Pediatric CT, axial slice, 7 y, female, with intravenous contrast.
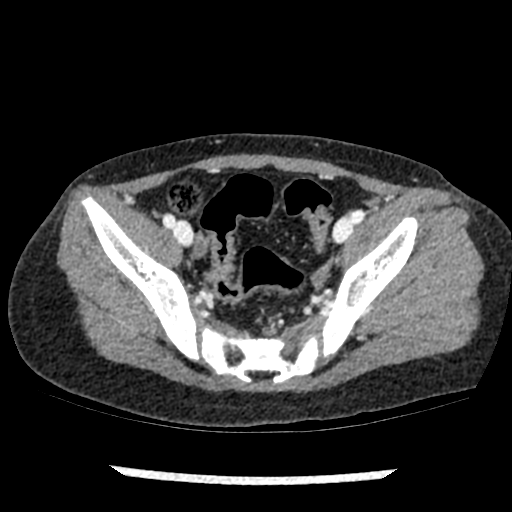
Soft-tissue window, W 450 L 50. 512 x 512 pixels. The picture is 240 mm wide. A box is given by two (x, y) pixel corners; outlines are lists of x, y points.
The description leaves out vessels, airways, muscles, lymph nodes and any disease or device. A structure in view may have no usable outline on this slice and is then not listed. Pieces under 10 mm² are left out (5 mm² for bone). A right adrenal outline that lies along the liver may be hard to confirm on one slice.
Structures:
| Organ or tissue | Where |
|---|---|
| Large intestine | outline (239, 171) (269, 178) (276, 189) (276, 200) (267, 221) (245, 218) (237, 221) (238, 227) (232, 236) (235, 270) (231, 283) (236, 281) (242, 253) (255, 243) (263, 243) (289, 257) (306, 272) (307, 282) (298, 293) (261, 290) (238, 302) (218, 298) (206, 277) (211, 266) (211, 242) (197, 223) (202, 206) (190, 216) (178, 215) (168, 206) (166, 192) (175, 181) (195, 182) (201, 189) (203, 205) (229, 175); outline (296, 177) (308, 177) (316, 180) (333, 196) (333, 205) (330, 208) (333, 220) (327, 227) (326, 249) (321, 254) (316, 253) (314, 249) (306, 217) (304, 215) (288, 217) (282, 206) (281, 190) (285, 184) |
| Bones | outline (88, 197) (103, 208) (143, 252) (177, 276) (195, 321) (197, 359) (187, 356) (174, 344) (144, 294) (107, 256) (82, 203); outline (205, 328) (228, 339) (277, 339) (283, 343) (279, 356) (290, 364) (296, 362) (306, 342) (314, 337) (317, 341) (318, 355) (313, 368) (308, 373) (293, 375) (281, 382) (274, 382) (274, 377) (280, 374) (278, 370) (247, 369) (244, 374) (250, 380) (244, 381) (234, 374) (217, 373) (203, 357) (201, 344) (202, 332) with a hole (227, 344) (233, 349) (237, 346) (244, 355) (244, 358) (235, 366) (229, 366) (225, 360) (224, 346); outline (406, 217) (412, 217) (417, 222) (414, 243) (406, 262) (354, 322) (338, 348) (325, 356) (323, 327) (332, 310) (332, 303) (344, 274) (377, 247) |
| Skin surface | outline (226, 133) (318, 136) (399, 154) (434, 169) (488, 206) (510, 226) (510, 302) (487, 362) (471, 386) (457, 393) (402, 407) (336, 420) (257, 427) (203, 427) (151, 419) (90, 401) (53, 385) (29, 366) (18, 348) (10, 323) (10, 285) (27, 243) (67, 187) (85, 171) (116, 156) (187, 138) |